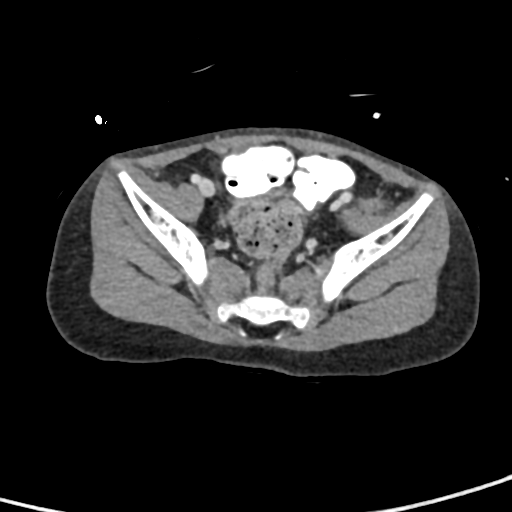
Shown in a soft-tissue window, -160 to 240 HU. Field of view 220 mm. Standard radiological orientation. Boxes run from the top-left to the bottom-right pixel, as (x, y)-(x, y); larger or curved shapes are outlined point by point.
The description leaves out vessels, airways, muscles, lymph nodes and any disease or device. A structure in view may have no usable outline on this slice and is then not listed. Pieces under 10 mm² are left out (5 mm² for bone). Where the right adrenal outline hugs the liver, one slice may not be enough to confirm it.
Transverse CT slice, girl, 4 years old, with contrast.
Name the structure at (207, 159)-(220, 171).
Urinary bladder.
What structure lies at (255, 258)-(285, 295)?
Rectum.
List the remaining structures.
- Large intestine: outline (268, 145) (283, 146) (296, 156) (319, 155) (340, 160) (355, 174) (353, 185) (338, 191) (315, 210) (307, 221) (301, 240) (286, 259) (280, 256) (259, 259) (248, 255) (237, 244) (227, 220) (231, 197) (225, 186) (222, 166) (225, 158) (246, 148); about 18.6 cm² on this slice
- Skeleton: outline (123, 171) (148, 197) (188, 228) (201, 244) (207, 272) (200, 283) (194, 282) (183, 266) (142, 221) (119, 177) (119, 174); outline (255, 296) (275, 298) (292, 308) (307, 309) (309, 316) (305, 325) (303, 327) (298, 327) (289, 319) (277, 319) (267, 323) (256, 323) (234, 312) (230, 313) (223, 321) (219, 317) (218, 308) (220, 306) (239, 305) (246, 299); outline (425, 193) (432, 199) (403, 238) (353, 277) (334, 298) (325, 299) (323, 282) (334, 263) (338, 250) (399, 217)
- Outer skin contour: outline (244, 126) (291, 126) (328, 132) (422, 172) (449, 193) (467, 221) (479, 266) (477, 319) (469, 338) (458, 350) (434, 363) (383, 375) (294, 377) (194, 359) (157, 363) (110, 361) (84, 353) (66, 341) (50, 314) (46, 288) (60, 222) (72, 195) (84, 179) (103, 160) (124, 150)